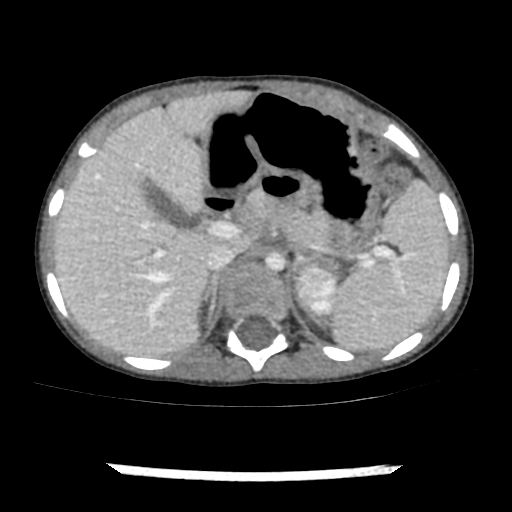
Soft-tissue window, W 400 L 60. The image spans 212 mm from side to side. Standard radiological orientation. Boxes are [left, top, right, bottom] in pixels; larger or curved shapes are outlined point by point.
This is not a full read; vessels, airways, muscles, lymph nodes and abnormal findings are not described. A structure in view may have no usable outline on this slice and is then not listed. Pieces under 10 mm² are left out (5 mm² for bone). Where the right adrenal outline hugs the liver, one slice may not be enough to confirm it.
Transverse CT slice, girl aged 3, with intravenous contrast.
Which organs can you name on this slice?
Liver, gallbladder, stomach, duodenum, right adrenal gland, spinal canal, pancreas, small intestine, left adrenal gland, left kidney, spleen and large intestine.
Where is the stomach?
Outline 261,89 299,99 351,124 357,151 381,204 379,225 367,249 351,253 333,246 334,226 313,211 312,187 301,175 266,168 257,174 249,189 237,195 217,195 206,189 202,139 207,126 216,114 247,103; about 27.2 cm² on this slice.
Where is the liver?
Outline 238,90 250,91 251,95 241,104 218,110 192,136 201,162 198,211 193,213 184,208 146,169 137,169 132,181 143,208 164,225 192,232 206,222 222,221 240,229 248,244 232,260 207,274 197,305 201,335 196,342 178,351 153,357 112,349 80,324 57,280 53,240 68,187 83,163 96,155 131,116 188,96; about 53.6 cm² on this slice.
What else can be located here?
- Gallbladder: outline 140,171 147,173 186,212 192,215 198,214 202,219 201,225 194,229 178,229 165,223 154,215 143,204 135,182 135,175; about 3.0 cm² on this slice
- Duodenum: [202, 194, 240, 213]
- Right adrenal gland: [202, 272, 219, 326]
- Spinal canal: [236, 315, 277, 349]
- Pancreas: outline 254,190 261,191 269,198 285,206 325,220 331,228 331,241 327,245 322,246 305,246 292,241 278,224 257,216 249,208 247,200; about 3.9 cm² on this slice
- Small intestine: [256, 170, 311, 210]; about 2.5 cm² on this slice
- Left adrenal gland: [291, 251, 307, 279]
- Left kidney: [294, 264, 338, 317]; about 3.1 cm² on this slice
- Spleen: outline 415,179 426,183 435,192 447,233 447,269 439,300 429,317 395,344 377,351 345,349 335,340 330,326 338,295 350,275 372,266 397,262 403,256 401,249 386,237 384,220 391,204; about 20.3 cm² on this slice
- Large intestine: outline 369,137 376,137 384,140 388,144 390,157 396,162 408,166 412,170 413,173 411,179 399,193 393,195 384,193 379,188 366,166 360,153 360,146 362,142; about 3.1 cm² on this slice
- Skeleton: [47, 273, 67, 315]; [49, 189, 64, 215]; [79, 143, 96, 157]; [125, 356, 169, 370]; outline 231,331 235,334 241,345 246,350 253,350 257,352 267,348 280,334 284,337 284,340 287,345 280,351 270,355 265,360 262,366 258,370 255,370 244,357 234,353 230,349 228,345 228,337; [323, 346, 353, 360]; [383, 333, 422, 360]; [384, 124, 418, 157]; [439, 193, 458, 234]; [441, 263, 459, 309]
- Outer skin contour: outline 235,75 300,75 343,84 406,123 431,149 451,177 465,206 473,237 472,283 456,323 439,343 416,360 390,371 336,383 203,387 139,379 105,367 80,351 55,323 39,288 34,240 44,194 74,138 102,108 132,90 177,78